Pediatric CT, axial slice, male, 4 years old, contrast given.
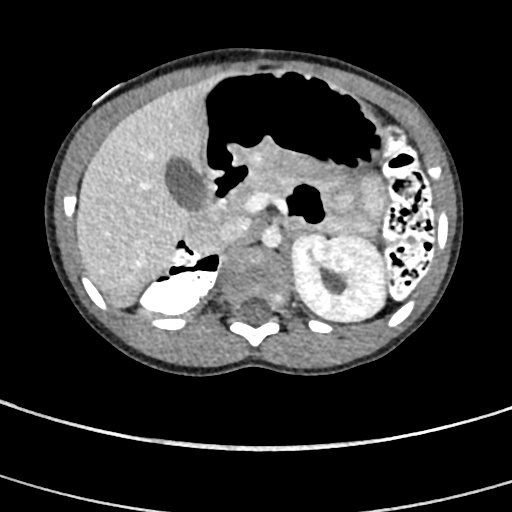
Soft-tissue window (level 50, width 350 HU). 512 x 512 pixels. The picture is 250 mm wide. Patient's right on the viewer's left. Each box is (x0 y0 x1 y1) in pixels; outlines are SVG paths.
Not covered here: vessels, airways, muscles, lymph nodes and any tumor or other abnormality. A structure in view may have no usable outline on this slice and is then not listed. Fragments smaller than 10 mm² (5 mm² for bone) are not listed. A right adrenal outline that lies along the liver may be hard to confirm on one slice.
Outlined structures:
Spinal canal: outline M253 294H258L264 297L271 306V313L269 317L264 323L257 326L251 325L246 322L242 318L239 310L241 302L246 297Z
Liver: outline M193 85L200 90L201 169L179 154L170 157L163 168L167 193L187 213L184 229L159 271L134 300L124 306L113 305L92 281L78 248L77 217L84 176L98 149L120 122L149 102Z
Gallbladder: outline M177 157L182 158L190 164L203 178L205 195L202 205L197 209L192 210L183 207L174 199L168 190L166 183V167L173 158Z
Stomach: outline M286 69L302 70L324 78L361 100L381 125L379 160L364 169L340 170L264 141L240 164L220 172L208 170L202 156V94L205 88L215 78L229 72Z
Pancreas: outline M262 172L271 173L277 177L283 185V193L281 195H276L270 192L256 190L244 203L243 212L233 213L229 205L230 198L241 188L249 177L256 173Z
Duodenum: outline M245 163L249 166L251 172L228 198L227 206L230 216L218 225V234L224 242L225 248L212 252L196 250L188 240V218L192 212L199 211L206 202L207 185L205 176L207 174H219Z
Small intestine: outline M264 143L278 152L305 158L329 170L344 173L372 170L378 173L385 183L388 197L380 243L349 231L333 235L313 231L293 219L285 206L286 187L282 180L273 171L253 172L248 161Z
Large intestine: outline M182 238L200 254L221 253V263L213 286L199 302L180 314L163 313L143 306L140 303L143 292L162 270L176 243Z; outline M388 124L399 127L413 146L428 181L433 210L431 263L402 301H396L390 294L383 247L390 194L379 163L384 150L383 126Z
Left kidney: outline M304 233L320 234L327 240L344 233L352 234L364 238L376 248L384 262L387 282L386 300L379 311L358 321H333L318 315L305 304L297 290L292 265L293 242Z
Skeleton: (64 196 75 215); (82 278 105 308); (153 318 184 330); outline M234 322H240L253 328H258L266 323L273 322L278 325V330L275 333L266 335L257 345H253L244 336L230 329V326Z; (309 320 331 332); (389 302 413 326); (428 167 440 177); (438 214 447 247)
Outer skin contour: outline M219 48L292 50L345 60L381 76L408 93L441 133L455 164L461 188L463 226L457 261L447 287L429 316L405 340L381 357L345 371L320 376L260 368L210 376L167 373L136 361L105 340L83 318L65 291L48 249L44 201L50 169L66 135L90 105L117 84L176 58Z